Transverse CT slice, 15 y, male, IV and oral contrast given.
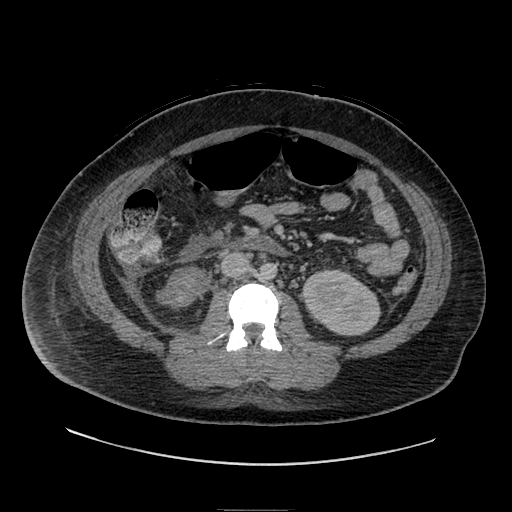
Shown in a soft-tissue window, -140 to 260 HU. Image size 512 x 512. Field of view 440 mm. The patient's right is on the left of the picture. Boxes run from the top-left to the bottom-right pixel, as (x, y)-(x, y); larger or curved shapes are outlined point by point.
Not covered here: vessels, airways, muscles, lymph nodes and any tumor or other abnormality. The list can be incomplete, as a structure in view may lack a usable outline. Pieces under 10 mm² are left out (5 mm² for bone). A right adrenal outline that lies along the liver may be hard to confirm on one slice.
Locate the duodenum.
Outline (252, 235) (265, 235) (269, 237) (290, 252) (291, 255) (281, 256) (258, 249) (243, 249) (234, 244) (237, 238).
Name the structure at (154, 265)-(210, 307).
Right kidney.
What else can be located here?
Small intestine: outline (290, 201) (297, 201) (302, 206) (301, 210) (297, 213) (279, 214) (276, 217) (276, 222) (269, 227) (264, 227) (257, 221) (238, 212) (242, 206) (249, 204) (260, 203) (265, 206) (268, 206); (322, 192)-(351, 211); outline (359, 169) (370, 169) (377, 173) (382, 193) (397, 217) (401, 237) (409, 245) (409, 253) (403, 262) (402, 269) (390, 276) (369, 276) (366, 264) (356, 256) (358, 251) (366, 245) (380, 242) (391, 245) (394, 242) (376, 222) (368, 194) (363, 189) (353, 189) (348, 185)
Large intestine: outline (143, 188) (152, 190) (159, 199) (155, 225) (162, 244) (162, 257) (135, 269) (130, 265) (123, 264) (115, 256) (110, 247) (107, 232) (110, 222) (127, 197) (135, 190); outline (257, 131) (313, 138) (355, 157) (359, 163) (357, 170) (341, 185) (314, 188) (291, 179) (276, 160) (228, 204) (217, 203) (205, 189) (189, 188) (186, 154); outline (408, 266) (412, 266) (416, 269) (417, 276) (411, 287) (406, 292) (395, 296) (392, 290)
Left kidney: outline (330, 269) (351, 276) (375, 296) (380, 313) (376, 323) (367, 331) (353, 336) (336, 333) (306, 306) (303, 299) (305, 280) (317, 272)
Bones: (219, 334)-(222, 336); outline (252, 283) (269, 288) (278, 301) (274, 329) (276, 338) (281, 346) (280, 350) (268, 349) (260, 344) (263, 339) (261, 334) (265, 326) (253, 321) (242, 325) (245, 333) (244, 339) (247, 344) (236, 350) (229, 351) (226, 349) (234, 325) (229, 314) (229, 301) (237, 289)
Skin surface: outline (252, 87) (323, 94) (355, 102) (381, 114) (398, 125) (431, 156) (459, 194) (481, 248) (485, 304) (479, 326) (465, 348) (457, 372) (439, 392) (388, 413) (339, 423) (275, 426) (192, 423) (128, 409) (69, 385) (53, 375) (34, 352) (22, 315) (24, 271) (34, 240) (68, 183) (115, 140) (156, 112) (212, 92)